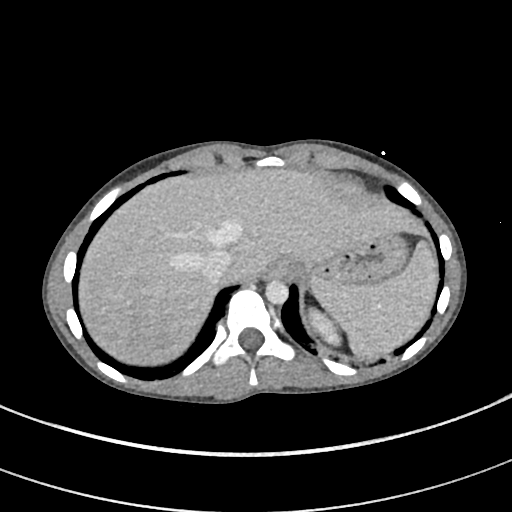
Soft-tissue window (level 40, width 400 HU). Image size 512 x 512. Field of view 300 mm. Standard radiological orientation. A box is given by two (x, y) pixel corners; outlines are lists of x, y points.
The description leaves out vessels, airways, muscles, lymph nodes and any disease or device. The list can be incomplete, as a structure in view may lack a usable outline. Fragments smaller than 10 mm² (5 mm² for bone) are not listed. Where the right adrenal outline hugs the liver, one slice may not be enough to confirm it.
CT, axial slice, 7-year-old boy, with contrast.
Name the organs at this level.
Spinal canal, right lung, left lung, heart, esophagus, liver, spleen, stomach, left adrenal gland and left kidney.
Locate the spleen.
Outline (421, 240) (429, 246) (435, 265) (433, 296) (424, 318) (395, 346) (368, 355) (355, 354) (347, 332) (315, 296) (310, 278) (313, 275) (350, 285) (386, 280) (407, 266).
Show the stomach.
Outline (383, 235) (399, 236) (407, 246) (405, 262) (389, 275) (365, 281) (341, 281) (314, 273) (309, 268) (314, 262).
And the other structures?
- Spinal canal: (239, 328)-(263, 350)
- Right lung: outline (132, 191) (132, 195) (117, 206) (100, 225) (85, 248) (80, 263) (78, 264) (81, 246) (84, 243) (85, 238) (93, 222) (98, 217) (101, 216) (120, 197); outline (223, 290) (227, 291) (227, 300) (223, 307) (223, 314) (214, 325) (213, 329) (215, 333) (211, 342) (183, 368) (177, 371) (175, 370) (167, 377) (155, 377) (153, 379) (135, 377) (103, 361) (95, 353) (92, 347) (92, 344) (94, 344) (116, 362) (127, 367) (153, 369) (171, 365) (185, 357) (209, 317) (217, 296)
- Left lung: outline (292, 287) (295, 287) (297, 290) (297, 313) (299, 316) (301, 326) (305, 333) (302, 339) (299, 340) (295, 339) (292, 336) (284, 326) (282, 321) (282, 308) (290, 296) (290, 290); (386, 187)-(411, 207)
- Heart: (319, 171)-(377, 208)
- Esophagus: (271, 260)-(290, 276)
- Liver: outline (251, 169) (282, 169) (311, 174) (323, 193) (336, 205) (358, 210) (379, 202) (386, 203) (411, 216) (427, 235) (407, 231) (383, 233) (314, 259) (279, 253) (257, 273) (222, 285) (188, 346) (169, 361) (135, 364) (120, 360) (103, 349) (93, 339) (84, 321) (79, 288) (84, 260) (104, 223) (135, 195) (163, 180)
- Left adrenal gland: (304, 282)-(313, 295)
- Left kidney: outline (310, 307) (318, 309) (331, 321) (339, 335) (339, 345) (332, 345) (327, 343) (314, 332) (308, 321) (308, 308)
- Skeleton: (63, 252)-(75, 281); (66, 309)-(81, 338); outline (115, 189) (118, 189) (118, 192) (113, 201) (99, 215) (93, 219) (90, 219) (91, 213) (98, 202); (97, 362)-(125, 382); outline (220, 325) (223, 327) (225, 331) (225, 337) (203, 364) (192, 373) (184, 375) (184, 370) (201, 355) (213, 342) (216, 337) (218, 326); outline (242, 290) (251, 290) (261, 298) (269, 314) (269, 326) (272, 331) (282, 343) (289, 346) (293, 351) (293, 356) (290, 359) (286, 360) (269, 354) (259, 355) (257, 352) (264, 343) (265, 337) (256, 327) (247, 326) (237, 337) (237, 342) (244, 352) (231, 355) (221, 363) (215, 362) (216, 352) (230, 334) (227, 324) (230, 302) (233, 296); (249, 370)-(257, 385); (257, 157)-(283, 165); (324, 359)-(355, 375); (398, 182)-(420, 204); (402, 338)-(425, 359); (437, 287)-(449, 313); (440, 235)-(451, 259)
- Outer skin contour: outline (304, 139) (341, 142) (384, 158) (413, 178) (451, 222) (465, 260) (465, 293) (451, 326) (422, 358) (391, 377) (358, 387) (315, 393) (261, 393) (231, 403) (201, 404) (154, 399) (122, 391) (94, 376) (68, 352) (50, 325) (44, 309) (44, 273) (69, 224) (105, 184) (145, 158) (189, 144) (233, 141) (270, 145)